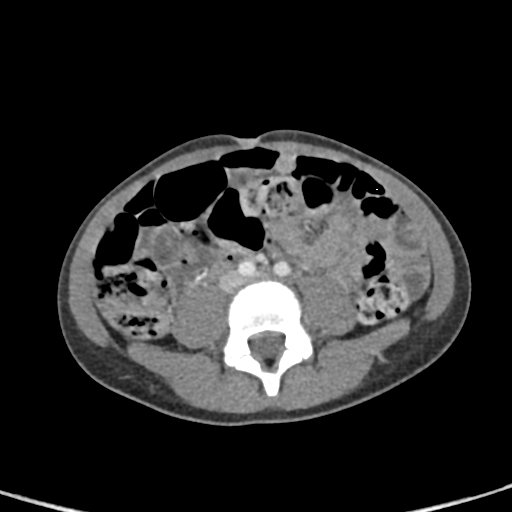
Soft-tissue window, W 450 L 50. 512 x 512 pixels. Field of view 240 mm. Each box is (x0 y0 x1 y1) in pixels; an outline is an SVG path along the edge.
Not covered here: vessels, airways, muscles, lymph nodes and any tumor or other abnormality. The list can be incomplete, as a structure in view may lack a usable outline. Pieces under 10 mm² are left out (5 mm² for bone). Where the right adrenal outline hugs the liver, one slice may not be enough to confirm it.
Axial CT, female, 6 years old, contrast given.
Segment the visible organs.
Small intestine: outline M252 145L350 162L379 180L405 208L427 242L431 277L422 296L412 304L400 276L393 269H386L367 281L352 297L334 277L299 273L287 261L269 258L259 252L234 264L217 278L199 283L177 300L170 278L139 242L141 228L137 216L121 207L154 176Z with a hole M266 174H289L298 180L304 175H318L336 189V201L329 210L311 216L269 222L245 216L240 208L239 188L247 178Z
Large intestine: outline M118 211L134 215L139 227L138 244L160 267L171 287L174 302L171 328L166 335L156 339L123 337L104 319L93 300L90 279L92 252L103 228Z; outline M266 176H291L298 182L306 176H317L334 189L335 199L327 209L307 215L264 220L253 214H245L241 203L242 186L252 178Z; (355 271 409 325)
Bones: outline M268 282L280 283L293 293L300 310L299 323L311 345V354L307 358L291 365L280 375L275 395L267 394L258 376L228 365L224 352L230 335V305L235 296L248 286Z with a hole M264 330L280 331L286 336L287 348L275 373L263 372L249 354L247 338Z
Skin surface: outline M277 130L309 132L344 144L403 175L439 208L462 245L470 276L467 314L452 343L425 369L381 395L335 413L286 423L218 426L187 421L146 407L97 382L82 369L68 348L57 305L62 263L88 214L123 181L185 142L221 135L253 139Z